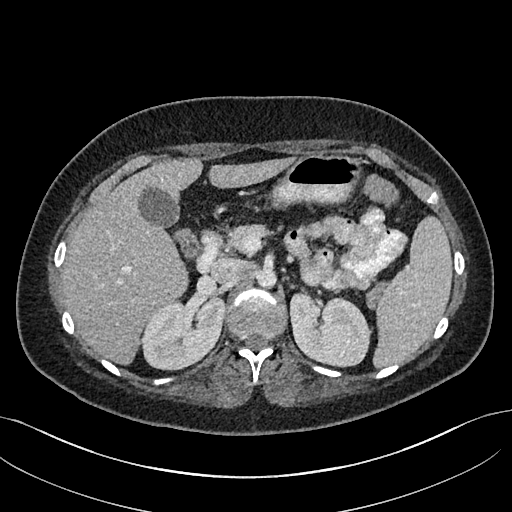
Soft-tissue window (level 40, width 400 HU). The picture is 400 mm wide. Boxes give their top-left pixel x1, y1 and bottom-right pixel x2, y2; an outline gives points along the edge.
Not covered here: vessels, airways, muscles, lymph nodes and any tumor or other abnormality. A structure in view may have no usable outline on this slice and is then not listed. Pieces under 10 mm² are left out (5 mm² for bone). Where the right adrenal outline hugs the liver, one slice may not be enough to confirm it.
Axial CT image, male aged 16, contrast given.
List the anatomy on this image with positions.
- Spinal canal: outline [252, 335, 259, 335, 264, 338, 265, 343, 261, 350, 253, 350, 248, 346, 248, 339]
- Liver: outline [186, 160, 199, 161, 202, 168, 199, 175, 179, 191, 178, 198, 165, 187, 146, 183, 135, 194, 134, 210, 147, 225, 167, 234, 187, 273, 187, 285, 180, 296, 162, 305, 144, 324, 131, 361, 127, 364, 114, 361, 97, 352, 74, 323, 63, 278, 68, 248, 83, 219, 121, 183, 152, 166]; outline [286, 157, 294, 157, 294, 159, 279, 172, 255, 183, 235, 187, 217, 187, 213, 185, 209, 179, 209, 170, 213, 165, 238, 165]
- Gallbladder: outline [148, 184, 158, 186, 169, 191, 178, 203, 178, 217, 173, 224, 166, 228, 159, 228, 150, 225, 136, 211, 135, 204, 137, 194, 145, 185]
- Spleen: outline [428, 216, 434, 216, 441, 222, 449, 243, 452, 273, 447, 302, 432, 331, 413, 352, 396, 363, 377, 367, 373, 364, 378, 344, 377, 304, 388, 285, 410, 262, 412, 238, 419, 223]
- Stomach: outline [313, 155, 347, 157, 356, 162, 361, 172, 355, 191, 340, 203, 300, 201, 286, 207, 276, 208, 270, 201, 270, 193, 273, 188, 296, 162]
- Pancreas: outline [256, 223, 263, 224, 269, 230, 269, 232, 266, 235, 249, 235, 246, 239, 245, 251, 241, 251, 228, 244, 228, 236, 234, 227]
- Duodenum: outline [202, 229, 209, 229, 217, 232, 222, 240, 222, 243, 218, 249, 217, 257, 211, 263, 209, 271, 206, 273, 198, 271, 196, 266, 196, 260, 200, 256, 204, 248, 199, 236, 200, 231]
- Small intestine: outline [370, 204, 383, 211, 387, 227, 407, 236, 408, 242, 400, 255, 379, 271, 364, 289, 339, 287, 328, 290, 321, 284, 305, 284, 300, 277, 298, 258, 284, 244, 287, 232, 302, 223, 316, 222, 330, 214, 352, 218, 358, 223]
- Large intestine: outline [182, 227, 189, 228, 202, 245, 201, 252, 197, 257, 193, 259, 186, 259, 182, 254, 180, 244, 176, 243, 171, 237, 173, 232]; outline [370, 174, 376, 174, 386, 179, 397, 188, 400, 195, 400, 201, 395, 208, 388, 209, 383, 204, 376, 203, 368, 199, 363, 194, 363, 187, 366, 178]; outline [383, 279, 386, 279, 389, 282, 381, 293, 375, 305, 375, 308, 371, 309, 366, 304, 365, 295]
- Right kidney: outline [212, 298, 222, 299, 224, 307, 219, 336, 208, 352, 196, 362, 179, 369, 161, 369, 151, 366, 144, 355, 142, 342, 144, 331, 152, 317, 165, 305, 173, 302, 180, 303, 183, 306, 183, 330, 191, 334, 197, 326, 196, 316, 199, 310]
- Left kidney: outline [295, 293, 307, 297, 319, 325, 324, 322, 322, 318, 324, 304, 334, 298, 347, 300, 359, 310, 369, 329, 367, 349, 359, 362, 350, 366, 329, 365, 308, 357, 300, 349, 294, 339, 290, 318, 290, 303]
- Bones: outline [61, 244, 64, 245, 65, 252, 62, 262, 57, 265, 54, 260, 54, 256, 58, 247]; outline [65, 313, 69, 315, 73, 322, 72, 332, 67, 331, 62, 324, 62, 317]; x1=102 y1=360 x2=118 y2=374; x1=156 y1=379 x2=167 y2=383; outline [252, 289, 262, 290, 266, 292, 273, 298, 274, 303, 270, 303, 261, 297, 251, 297, 248, 299, 244, 299, 237, 304, 235, 303, 237, 297, 241, 293]; outline [266, 348, 270, 348, 272, 351, 262, 361, 259, 367, 259, 372, 255, 379, 250, 362, 247, 358, 240, 354, 240, 351, 246, 349, 257, 355]; x1=315 y1=366 x2=338 y2=375; x1=377 y1=366 x2=396 y2=377; x1=429 y1=194 x2=436 y2=201; outline [443, 318, 447, 321, 447, 326, 443, 333, 436, 337, 434, 335, 436, 327]; outline [456, 253, 459, 253, 463, 259, 463, 269, 459, 273, 454, 266, 454, 257]
- Skin surface: outline [209, 96, 324, 96, 360, 102, 402, 120, 449, 163, 477, 209, 493, 264, 493, 312, 489, 332, 475, 358, 458, 375, 410, 401, 335, 427, 275, 435, 214, 435, 153, 427, 111, 415, 84, 403, 32, 364, 18, 333, 16, 288, 26, 242, 48, 189, 62, 169, 93, 138, 115, 122, 153, 106]